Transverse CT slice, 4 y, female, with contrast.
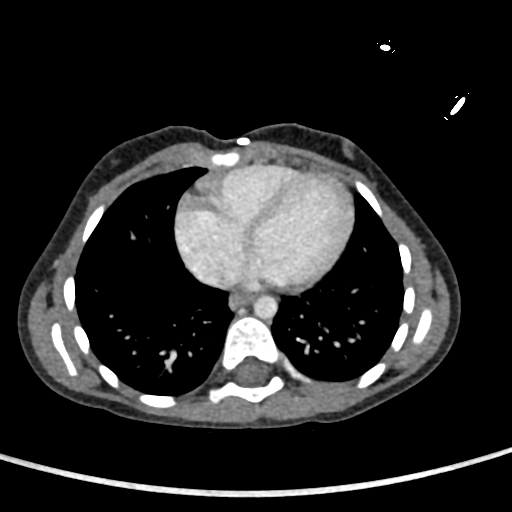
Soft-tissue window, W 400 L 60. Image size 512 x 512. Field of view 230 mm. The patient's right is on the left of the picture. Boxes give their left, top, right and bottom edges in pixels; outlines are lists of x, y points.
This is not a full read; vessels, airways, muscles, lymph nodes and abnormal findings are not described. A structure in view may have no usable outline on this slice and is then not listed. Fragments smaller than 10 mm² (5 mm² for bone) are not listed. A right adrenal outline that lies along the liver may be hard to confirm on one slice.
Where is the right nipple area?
At left=106, top=151, right=119, bottom=164.
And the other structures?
Vertebral canal: left=235, top=357, right=269, bottom=386
Right lung: outline (191, 168) (202, 172) (185, 186) (172, 208) (171, 238) (183, 269) (198, 284) (225, 295) (225, 307) (231, 315) (225, 324) (221, 348) (203, 373) (206, 367) (203, 355) (208, 349) (204, 345) (188, 344) (176, 334) (175, 339) (166, 345) (159, 340) (159, 348) (144, 356) (140, 344) (152, 339) (149, 330) (144, 327) (138, 334) (132, 329) (127, 330) (123, 323) (112, 331) (131, 345) (125, 348) (124, 356) (104, 361) (90, 342) (76, 300) (76, 277) (86, 245) (104, 215) (128, 189) with a hole (122, 224) (131, 227) (140, 241) (131, 242) (127, 232) (120, 227) with a hole (198, 305) (207, 309) (213, 305) (214, 308) (209, 313) (200, 313) (190, 324) (187, 319); left=180, top=353, right=202, bottom=367
Left lung: outline (359, 197) (367, 203) (396, 246) (401, 268) (401, 307) (395, 330) (375, 358) (361, 355) (355, 349) (364, 341) (360, 328) (369, 322) (364, 317) (350, 321) (352, 331) (338, 339) (325, 322) (325, 305) (318, 301) (326, 291) (323, 286) (325, 280) (343, 259) (354, 235) (356, 200) with a hole (345, 284) (365, 287) (354, 296) (344, 296)
Heart: outline (258, 164) (327, 173) (338, 179) (351, 195) (353, 224) (343, 246) (330, 265) (298, 293) (209, 285) (192, 272) (178, 248) (175, 218) (185, 192) (210, 172)
Esophagus: left=234, top=291, right=252, bottom=305
Left nipple area: left=341, top=137, right=356, bottom=160
Bone: outline (54, 324) (57, 324) (60, 328) (63, 346) (76, 372) (74, 375) (70, 374) (62, 356) (54, 345) (51, 334) (52, 327); left=63, top=277, right=74, bottom=309; left=74, top=326, right=88, bottom=353; left=83, top=207, right=103, bottom=240; left=99, top=366, right=117, bottom=386; left=140, top=395, right=174, bottom=407; outline (274, 377) (278, 377) (281, 380) (282, 386) (259, 401) (249, 401) (236, 395) (227, 395) (215, 402) (210, 398) (210, 393) (212, 391) (219, 390) (230, 382) (239, 387) (257, 388) (267, 386); left=212, top=153, right=238, bottom=165; left=223, top=318, right=277, bottom=369; outline (357, 182) (363, 184) (371, 192) (379, 205) (381, 211) (380, 214) (373, 208) (358, 190) (356, 185); left=358, top=364, right=384, bottom=387; left=392, top=324, right=407, bottom=350; left=399, top=245, right=410, bottom=272; left=404, top=287, right=414, bottom=312; left=413, top=310, right=431, bottom=343
Body surface (skin): outline (282, 123) (330, 132) (362, 149) (397, 187) (440, 243) (459, 289) (457, 331) (440, 363) (413, 386) (356, 416) (335, 422) (273, 429) (190, 431) (153, 425) (82, 405) (50, 388) (36, 374) (23, 351) (17, 325) (18, 304) (30, 271) (95, 164) (119, 144) (161, 128) (188, 126) (219, 136) (235, 136)